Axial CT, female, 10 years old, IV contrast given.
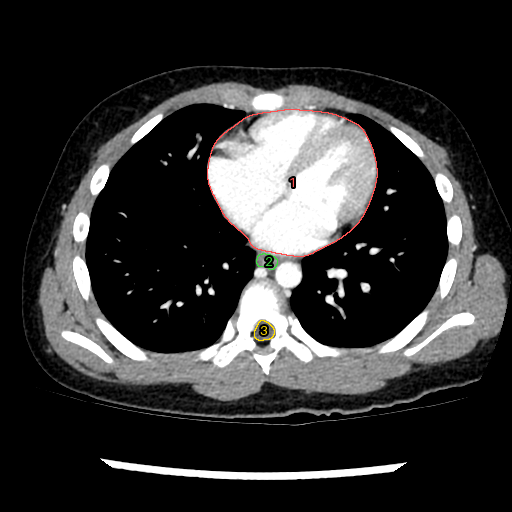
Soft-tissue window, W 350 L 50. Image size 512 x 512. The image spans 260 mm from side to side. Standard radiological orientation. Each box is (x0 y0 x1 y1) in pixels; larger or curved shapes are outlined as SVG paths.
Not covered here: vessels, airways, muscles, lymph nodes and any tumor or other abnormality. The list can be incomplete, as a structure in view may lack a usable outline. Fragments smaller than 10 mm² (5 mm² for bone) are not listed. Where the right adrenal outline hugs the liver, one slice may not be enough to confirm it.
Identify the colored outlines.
1: heart
2: esophagus
3: spinal canal
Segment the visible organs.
- Right lung: outline M195 104H211L242 113L209 148L205 179L221 217L244 238L242 247L253 253V268L239 292L233 312L212 343L196 349L157 351L129 339L100 308L86 261V246L94 205L114 167L165 118Z with a hole M197 131L203 136L197 152L200 158L196 160L194 157L189 162L185 154L193 146Z with a hole M208 275L216 290L214 297L207 294L202 284Z with a hole M197 283L203 287L198 298L193 290Z with a hole M171 297L184 299L186 303L181 308L174 303L168 320L165 311L159 310L158 306Z
- Heart: outline M284 109L328 112L358 124L371 144L377 168L375 187L359 222L341 238L304 256L253 247L224 216L207 179L212 147L224 132L249 115Z
- Spinal canal: (254 320 274 340)
- Esophagus: (256 253 277 269)
- Left lung: outline M359 117L373 121L393 135L429 173L443 205L447 253L429 300L395 334L371 345H329L313 337L302 326L290 299L304 277L302 261L351 232L374 197L378 160L366 128L357 119Z with a hole M358 241H367L368 245L356 251L354 245Z with a hole M371 245L383 249L370 256L367 249Z with a hole M332 265L344 267L350 274L344 281V299L336 298L346 312L344 320L323 300V294L337 284L325 275L324 270Z with a hole M360 280L370 283L371 295L361 293L357 284Z
- Bones: outline M65 331L78 333L91 340L97 344L112 360L110 362H107L87 348L72 341H69L62 335V332Z; (73 212 89 241); (73 256 89 299); (90 165 108 194); outline M98 319L108 323L139 349L144 354L145 359H133L121 352L99 328L96 321Z; outline M159 114L161 115L159 121L147 133L133 142L131 140L134 134L147 121Z; outline M257 284H263L264 288L273 291L278 312L282 316L286 319L288 317L296 319L311 338L335 350L338 354L319 356L310 349L312 357L304 361L283 346L270 362L269 372L265 373L254 354L273 353L275 349L270 342L276 332L271 322L261 318L249 333L255 344L251 350L240 351L222 367L214 363L213 356L203 359L200 356L201 353L211 346L218 344L219 351L238 336L236 323L240 316L242 298L250 287Z with a hole M289 322L292 333L303 341L307 348L286 333Z; (223 321 234 340); (252 94 282 110); outline M424 312H426V319L424 324L420 330L405 345L394 351H381V349L387 343L391 341L415 318Z; outline M393 127L409 136L419 146L423 154L419 156L405 145L391 130V128Z; outline M466 312L470 313L474 317L472 323L466 325L459 324L449 327L439 333L415 353L411 355H406L404 353L406 350L421 343L452 316Z; (435 174 453 201); (440 259 456 297); (447 216 462 244)
- Skin surface: outline M201 65L336 67L368 72L431 94L457 117L510 220V301L489 358L474 380L411 403L363 413L219 421L113 407L63 387L45 372L34 357L24 332L22 271L34 217L66 142L87 113L114 92L162 72Z